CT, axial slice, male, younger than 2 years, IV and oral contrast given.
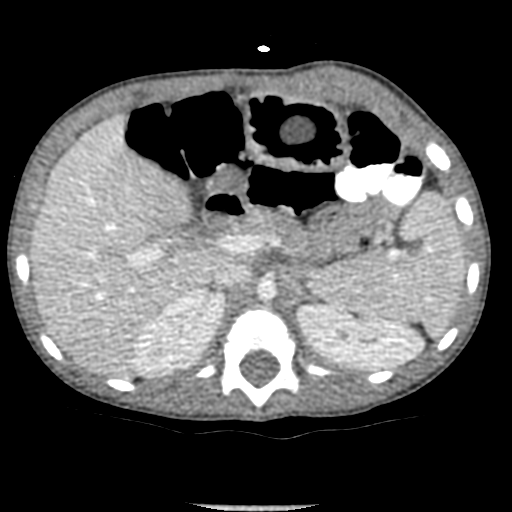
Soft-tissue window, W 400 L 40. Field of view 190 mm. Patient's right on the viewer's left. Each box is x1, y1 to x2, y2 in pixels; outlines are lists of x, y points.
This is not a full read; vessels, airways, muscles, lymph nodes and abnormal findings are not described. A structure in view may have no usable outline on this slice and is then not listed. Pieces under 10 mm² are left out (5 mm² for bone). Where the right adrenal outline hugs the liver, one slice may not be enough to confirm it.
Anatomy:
Spinal canal: x1=240 y1=348 x2=278 y2=384. Liver at outline [121, 113, 124, 115, 121, 128, 123, 147, 186, 187, 192, 208, 184, 231, 187, 241, 224, 254, 238, 272, 218, 284, 199, 285, 184, 291, 139, 325, 128, 353, 128, 364, 135, 375, 132, 380, 95, 374, 60, 348, 38, 312, 30, 261, 31, 240, 54, 164, 86, 130]; 41.9 cm². Spleen: outline [427, 190, 442, 194, 453, 209, 464, 258, 459, 299, 446, 327, 436, 338, 419, 321, 358, 311, 322, 299, 308, 289, 305, 278, 309, 270, 410, 251, 413, 246, 400, 236, 400, 224, 413, 202]; 16.2 cm². Stomach at outline [259, 91, 292, 94, 339, 109, 345, 133, 345, 151, 341, 162, 334, 167, 302, 167, 268, 163, 256, 158, 248, 143, 244, 97]; 9.1 cm². Pancreas at outline [255, 211, 283, 213, 294, 219, 303, 229, 309, 240, 310, 257, 303, 260, 294, 259, 288, 254, 284, 242, 277, 235, 272, 233, 242, 230, 240, 227, 242, 220, 248, 214]; 2.5 cm². Duodenum: x1=200 y1=168 x2=246 y2=231; 3.2 cm². The small intestine is at outline [350, 108, 366, 108, 375, 112, 421, 158, 426, 172, 419, 189, 396, 220, 389, 216, 377, 217, 361, 239, 357, 252, 325, 260, 313, 248, 307, 219, 322, 208, 345, 201, 338, 192, 337, 177, 348, 149, 346, 112]; 13.2 cm². Large intestine: outline [220, 88, 231, 90, 240, 101, 246, 152, 251, 160, 277, 167, 333, 170, 336, 173, 335, 191, 342, 200, 318, 207, 303, 216, 285, 210, 251, 207, 245, 191, 246, 174, 240, 166, 226, 165, 205, 179, 185, 180, 165, 172, 124, 145, 124, 123, 134, 106]; x1=369 y1=218 x2=396 y2=246; 18.3 cm². Right kidney at outline [200, 288, 221, 292, 225, 301, 219, 327, 204, 352, 195, 362, 171, 375, 146, 378, 137, 373, 130, 363, 130, 356, 141, 328, 172, 302]; 7.7 cm². Left kidney at outline [312, 303, 334, 306, 364, 318, 399, 322, 415, 330, 425, 345, 418, 355, 393, 367, 364, 372, 343, 369, 318, 354, 300, 332, 296, 310]; 8.2 cm². Bones: x1=16 y1=256 x2=28 y2=282; x1=41 y1=335 x2=61 y2=359; x1=109 y1=379 x2=133 y2=390; x1=198 y1=365 x2=213 y2=377; outline [258, 309, 264, 309, 277, 316, 284, 324, 288, 337, 294, 344, 290, 368, 297, 379, 297, 388, 294, 391, 283, 387, 277, 388, 259, 406, 240, 388, 232, 388, 224, 393, 222, 387, 226, 366, 224, 346, 228, 341, 227, 336, 237, 318, 249, 310] with a hole [259, 347, 270, 351, 280, 362, 281, 369, 269, 383, 261, 388, 255, 388, 241, 375, 238, 364, 250, 349]; x1=308 y1=365 x2=327 y2=375; x1=369 y1=371 x2=391 y2=383; x1=426 y1=143 x2=449 y2=170; x1=438 y1=329 x2=456 y2=349; x1=455 y1=197 x2=472 y2=225; x1=467 y1=263 x2=479 y2=292. Skin surface at outline [320, 60, 357, 64, 397, 85, 445, 132, 471, 172, 487, 220, 490, 272, 481, 316, 462, 351, 439, 375, 409, 395, 364, 413, 329, 419, 294, 418, 267, 422, 167, 419, 106, 405, 64, 383, 40, 359, 20, 325, 2, 258, 18, 183, 32, 151, 46, 130, 86, 96, 129, 78, 190, 70, 275, 68].